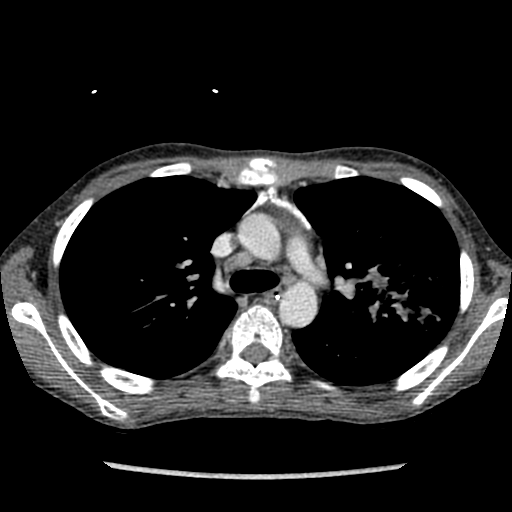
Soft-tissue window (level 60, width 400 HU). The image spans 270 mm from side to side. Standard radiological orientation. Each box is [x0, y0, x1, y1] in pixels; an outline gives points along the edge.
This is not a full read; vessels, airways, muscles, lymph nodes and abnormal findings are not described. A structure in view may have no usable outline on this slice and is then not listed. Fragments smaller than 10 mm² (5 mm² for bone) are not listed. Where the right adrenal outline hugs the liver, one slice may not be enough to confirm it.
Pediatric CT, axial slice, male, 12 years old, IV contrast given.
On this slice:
Right lung: outline 169,176 202,180 222,190 252,192 255,197 236,221 214,237 209,248 213,261 209,287 218,296 235,303 233,316 202,361 176,375 151,377 107,363 86,344 64,306 60,265 72,235 95,204 139,180 with a hole 186,257 194,261 190,266 184,270 172,267 with a hole 196,272 200,279 194,283 196,287 193,290 188,290 183,276 with a hole 158,293 170,295 137,312 126,313 147,303 with a hole 194,293 198,298 188,312 183,301
Thymus: outline 270,186 273,186 280,196 286,198 295,205 309,223 311,228 310,229 306,230 292,214 269,201 264,202 243,217 243,215 255,202 258,194 262,190
Spinal canal: [244, 344, 267, 362]
Esophagus: [264, 288, 282, 305]
Left lung: outline 358,176 402,186 431,203 441,213 455,237 459,253 459,302 445,334 416,363 390,379 350,385 338,383 315,371 301,357 292,338 293,332 314,321 322,301 331,293 353,300 358,291 357,285 369,283 377,297 372,303 367,302 367,312 373,324 379,318 387,318 389,309 404,324 413,316 421,326 429,316 437,322 442,319 426,305 411,307 408,304 410,289 407,287 400,292 392,288 390,276 381,271 380,262 368,267 362,275 329,275 324,237 296,204 294,195 301,188
Bones: outline 22,302 30,303 37,310 50,341 72,371 92,392 97,394 103,400 107,401 116,408 125,412 124,417 119,414 116,414 113,417 105,415 92,394 73,378 60,363 52,351 46,338 33,326 23,322 19,322 14,318 11,314 12,308 17,303; outline 87,200 91,200 91,204 71,233 58,262 55,263 53,258 54,246 61,227 71,213 80,204; outline 60,316 65,317 69,321 83,342 88,352 90,361 89,364 81,361 70,349 59,326; outline 105,368 114,368 147,378 151,381 151,388 144,393 131,393 121,390 110,384 104,378 101,371; [151, 163, 190, 176]; outline 254,306 266,308 277,322 281,333 279,351 275,355 260,341 254,340 244,347 238,356 254,368 261,362 275,359 287,371 290,378 288,380 267,381 256,387 258,398 252,401 250,399 252,387 248,383 229,376 221,377 217,372 232,358 234,325 243,313; outline 257,158 267,159 274,164 264,165 267,169 267,172 269,174 273,174 275,177 275,180 272,183 252,184 245,183 240,180 241,173 245,169 251,170 253,168 251,167 250,162 253,159; [335, 166, 357, 177]; outline 442,347 446,348 445,354 439,364 430,374 419,383 411,387 405,389 397,389 398,380 404,373 428,355; outline 402,178 411,178 425,184 437,194 441,201 441,204 437,205 409,188 402,182; outline 499,298 506,298 506,303 504,305 504,313 502,317 492,322 482,331 461,361 433,388 421,403 414,403 414,399 423,392 464,350 471,337 482,323 490,306; outline 462,253 465,253 469,258 473,269 473,290 469,303 463,310 461,307 460,271 460,259
Skin surface: outline 168,142 286,152 348,146 378,147 408,154 439,171 460,192 492,238 511,257 510,303 491,355 478,379 457,395 421,414 377,424 289,419 194,419 141,429 119,429 83,415 44,391 24,364 1,301 1,249 98,164 136,148